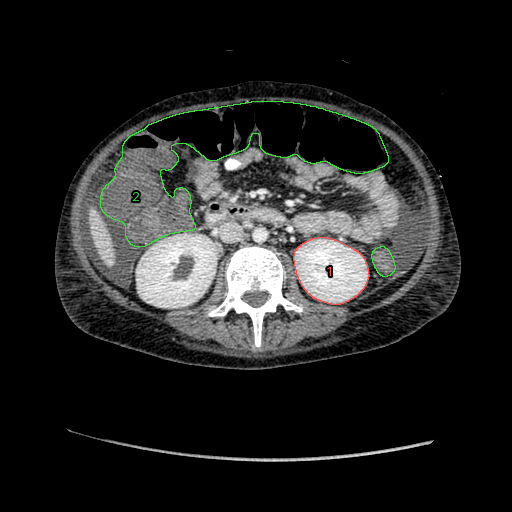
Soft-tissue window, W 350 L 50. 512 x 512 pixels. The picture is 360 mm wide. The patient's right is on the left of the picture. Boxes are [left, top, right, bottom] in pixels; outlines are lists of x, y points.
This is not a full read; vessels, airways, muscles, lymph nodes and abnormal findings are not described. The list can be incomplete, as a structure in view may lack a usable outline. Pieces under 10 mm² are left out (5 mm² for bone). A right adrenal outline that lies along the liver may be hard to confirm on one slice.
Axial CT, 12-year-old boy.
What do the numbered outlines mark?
1: left kidney
2: large intestine
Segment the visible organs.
- Liver: outline 92,205 95,207 103,219 113,243 115,257 112,267 108,267 104,263 98,254 92,239 88,219 88,213
- Duodenum: [204, 201, 286, 226]
- Small intestine: [194, 157, 223, 200]; [224, 147, 262, 170]; outline 293,156 297,157 307,164 329,164 337,169 337,171 328,177 323,177 314,181 311,184 312,189 306,190 291,183 291,180 295,172 285,163 285,160; outline 379,170 397,198 399,221 395,227 385,229 377,240 364,243 325,232 302,235 294,228 291,219 300,212 341,210 361,218 371,208 372,201 365,192 346,183 343,180 343,174 363,175
- Large intestine: outline 251,101 306,104 364,122 379,133 388,162 372,171 354,173 326,161 310,163 296,154 275,156 260,148 257,133 251,135 245,149 211,161 189,145 176,143 171,149 177,154 178,161 171,169 162,169 160,175 165,190 172,197 176,188 188,191 191,200 189,212 195,228 170,233 145,246 130,244 124,224 107,216 100,207 102,189 115,175 114,168 122,156 124,141 148,124 175,114; [371, 246, 395, 276]
- Right kidney: outline 183,233 203,234 216,243 219,257 213,280 198,300 182,308 159,308 144,302 138,296 135,285 135,269 140,258 154,243
- Left kidney: outline 317,237 337,240 358,251 365,259 369,274 367,282 364,288 348,301 331,304 318,300 307,293 298,279 293,260 294,251 302,243
- Skeleton: outline 246,247 263,248 275,255 284,272 281,284 282,297 301,308 301,311 286,309 278,303 275,311 266,311 262,318 258,346 255,344 254,325 247,312 238,313 233,307 230,307 224,315 209,315 226,298 228,291 226,272 231,258 237,251 with a hole 250,289 266,289 271,297 262,306 253,308 240,299 241,294
- Outer skin contour: outline 254,80 294,82 334,90 383,113 417,143 439,175 457,235 461,269 457,289 449,305 418,330 389,345 341,357 267,369 226,369 178,363 104,341 80,329 62,305 54,273 54,250 62,206 80,165 113,130 161,100 186,92